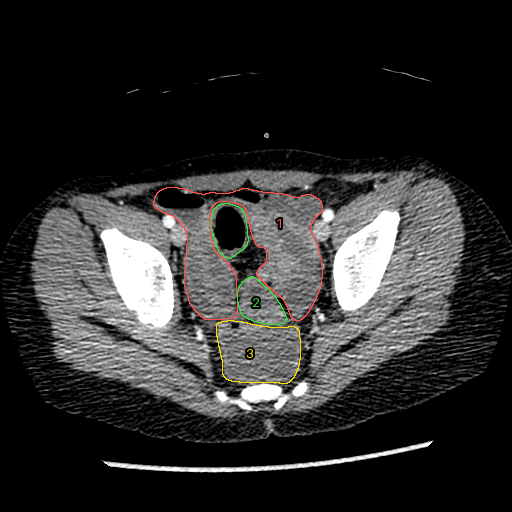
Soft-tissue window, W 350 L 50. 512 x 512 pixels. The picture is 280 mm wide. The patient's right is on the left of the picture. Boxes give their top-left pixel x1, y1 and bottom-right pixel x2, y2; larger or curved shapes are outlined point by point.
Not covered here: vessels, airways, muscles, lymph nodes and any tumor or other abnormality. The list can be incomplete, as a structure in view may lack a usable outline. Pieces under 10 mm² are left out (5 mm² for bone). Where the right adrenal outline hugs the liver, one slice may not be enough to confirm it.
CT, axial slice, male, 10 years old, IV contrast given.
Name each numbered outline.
1: small intestine
2: large intestine
3: rectum
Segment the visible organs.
| Label | Position |
|---|---|
| Small intestine | outline [166, 187, 202, 194, 248, 188, 295, 197, 311, 194, 318, 198, 322, 210, 310, 228, 319, 250, 322, 278, 307, 314, 300, 320, 293, 319, 284, 301, 257, 276, 258, 268, 266, 260, 266, 250, 255, 244, 246, 210, 237, 203, 219, 201, 210, 210, 211, 240, 215, 251, 235, 273, 237, 313, 223, 319, 201, 317, 190, 305, 184, 286, 186, 231, 172, 215, 160, 211, 153, 204, 156, 193] |
| Large intestine | x1=211 y1=203 x2=248 y2=258; x1=237 y1=276 x2=287 y2=324 |
| Rectum | outline [227, 320, 269, 327, 296, 327, 299, 330, 300, 359, 294, 377, 287, 383, 239, 382, 226, 379, 222, 374, 216, 324] |
| Skeleton | outline [112, 228, 129, 238, 148, 244, 163, 256, 169, 266, 173, 307, 170, 318, 160, 328, 150, 327, 153, 325, 150, 322, 141, 322, 137, 312, 126, 306, 117, 290, 101, 237, 104, 230]; x1=217 y1=392 x2=227 y2=401; x1=233 y1=400 x2=250 y2=409; x1=242 y1=384 x2=280 y2=401; x1=274 y1=396 x2=285 y2=408; x1=293 y1=382 x2=306 y2=395; outline [384, 210, 395, 211, 399, 216, 393, 248, 386, 268, 378, 287, 368, 300, 353, 310, 345, 310, 340, 305, 335, 290, 333, 277, 335, 256, 350, 236, 370, 224] |
| Outer skin contour | outline [264, 148, 299, 149, 343, 158, 416, 156, 457, 177, 484, 200, 510, 233, 511, 272, 510, 299, 489, 359, 479, 375, 463, 387, 425, 405, 377, 417, 347, 431, 270, 438, 224, 447, 151, 439, 66, 413, 50, 404, 24, 363, 1, 299, 1, 248, 23, 218, 57, 188, 78, 178, 133, 172, 203, 154] |